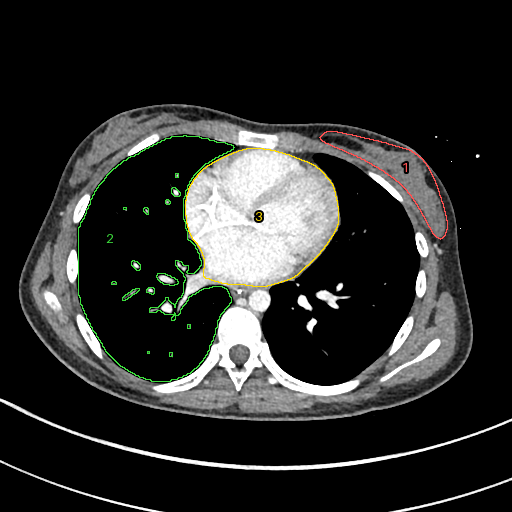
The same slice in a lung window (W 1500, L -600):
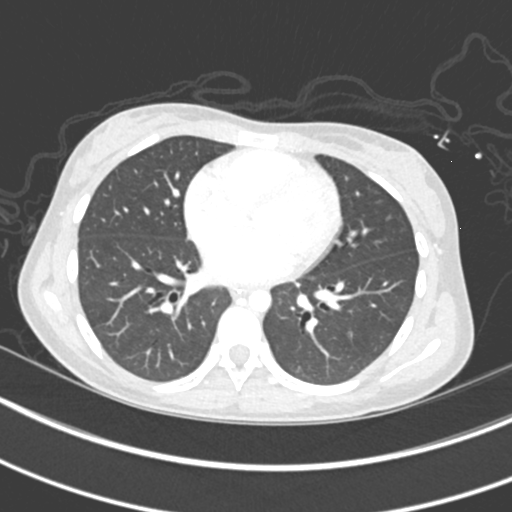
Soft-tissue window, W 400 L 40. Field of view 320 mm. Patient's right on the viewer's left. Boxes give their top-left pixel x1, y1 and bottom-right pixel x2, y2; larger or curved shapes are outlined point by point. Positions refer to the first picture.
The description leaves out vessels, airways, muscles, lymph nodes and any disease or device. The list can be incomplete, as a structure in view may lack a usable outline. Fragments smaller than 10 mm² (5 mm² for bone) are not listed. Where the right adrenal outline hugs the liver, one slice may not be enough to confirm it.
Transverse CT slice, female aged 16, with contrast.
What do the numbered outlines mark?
1: left breast
2: right lung
3: heart
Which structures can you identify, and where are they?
[{"structure": "spinal canal", "location": ["x1=229 y1=345 x2=249 y2=363"]},
{"structure": "right lung", "location": ["outline [183, 135, 225, 142, 234, 147, 206, 163, 193, 176, 185, 191, 183, 218, 187, 238, 195, 245, 201, 265, 194, 273, 187, 273, 188, 266, 176, 260, 175, 264, 185, 277, 181, 297, 175, 307, 166, 297, 158, 307, 151, 307, 149, 311, 160, 310, 177, 315, 189, 296, 212, 286, 226, 288, 231, 302, 220, 315, 209, 350, 196, 368, 177, 379, 151, 381, 120, 366, 105, 351, 86, 318, 78, 295, 78, 227, 94, 191, 113, 168, 165, 138] with a hole [158, 273, 169, 275, 178, 282, 164, 284, 157, 278]"], "area": "about 97.3 cm² on this slice"},
{"structure": "left lung", "location": ["outline [318, 154, 333, 156, 353, 165, 392, 196, 411, 224, 419, 255, 413, 300, 391, 342, 357, 374, 329, 385, 303, 381, 285, 371, 274, 358, 262, 329, 262, 320, 272, 303, 270, 289, 285, 282, 299, 286, 297, 279, 336, 241, 342, 224, 336, 186, 316, 161] with a hole [339, 281, 344, 286, 337, 293, 350, 297, 339, 300, 340, 308, 334, 310, 317, 299, 314, 293, 320, 288, 334, 291] with a hole [300, 293, 312, 304, 311, 312, 295, 301] with a hole [312, 316, 318, 322, 311, 334, 305, 329, 305, 323]"], "area": "about 78.7 cm² on this slice"},
{"structure": "heart", "location": ["outline [246, 148, 275, 150, 315, 165, 332, 183, 338, 206, 337, 227, 320, 253, 294, 277, 267, 286, 227, 284, 205, 278, 202, 253, 186, 223, 185, 200, 193, 179, 212, 162]"], "area": "about 65.6 cm² on this slice"},
{"structure": "esophagus", "location": ["x1=231 y1=286 x2=251 y2=297"]},
{"structure": "right breast", "location": ["outline [142, 111, 175, 112, 185, 116, 188, 120, 161, 125, 144, 133, 101, 160, 78, 185, 71, 185, 68, 181, 68, 175, 72, 163, 94, 132, 119, 116]"], "area": "about 11.8 cm² on this slice"},
{"structure": "left breast", "location": ["outline [326, 131, 337, 131, 386, 142, 409, 149, 421, 157, 435, 180, 443, 203, 447, 220, 445, 235, 440, 239, 432, 233, 411, 196, 392, 177, 363, 159, 322, 141, 319, 137]"], "area": "about 16.3 cm² on this slice"},
{"structure": "skeleton", "location": ["x1=44 y1=292 x2=59 y2=308", "x1=66 y1=250 x2=77 y2=281", "outline [86, 194, 89, 196, 87, 205, 80, 219, 75, 222, 73, 220, 75, 207, 82, 197]", "outline [78, 315, 80, 315, 85, 320, 96, 338, 101, 351, 101, 357, 98, 356, 92, 350, 82, 335, 77, 322]", "outline [154, 134, 156, 134, 158, 137, 154, 142, 132, 154, 128, 154, 128, 152, 134, 146]", "outline [234, 307, 248, 310, 255, 316, 259, 325, 259, 340, 267, 345, 275, 363, 293, 378, 317, 386, 334, 386, 354, 380, 357, 380, 357, 385, 339, 394, 308, 394, 291, 389, 277, 380, 271, 383, 269, 380, 274, 376, 263, 362, 260, 366, 252, 368, 237, 390, 228, 370, 219, 364, 222, 358, 219, 354, 213, 366, 190, 388, 176, 392, 156, 390, 155, 386, 180, 380, 201, 366, 212, 346, 220, 341, 218, 329, 223, 315] with a hole [237, 343, 250, 349, 250, 356, 244, 364, 246, 368, 244, 372, 233, 372, 230, 369, 234, 364, 229, 358, 228, 350]", "x1=238 y1=131 x2=277 y2=148", "outline [370, 172, 382, 177, 396, 190, 402, 199, 399, 200, 392, 195, 370, 175]", "outline [436, 338, 440, 341, 440, 344, 435, 351, 423, 359, 403, 367, 387, 379, 383, 381, 381, 380, 384, 376, 396, 368, 410, 362, 417, 357, 426, 346]", "outline [409, 317, 411, 317, 413, 320, 410, 332, 403, 343, 393, 353, 390, 354, 390, 350, 396, 335, 404, 322]", "x1=416 y1=232 x2=428 y2=256", "x1=416 y1=270 x2=426 y2=296"]},
{"structure": "outer skin contour", "location": ["outline [156, 104, 192, 104, 274, 125, 327, 122, 355, 126, 396, 140, 416, 152, 443, 185, 455, 216, 459, 263, 473, 328, 471, 347, 462, 365, 444, 383, 412, 401, 349, 419, 322, 423, 213, 421, 153, 411, 111, 397, 69, 369, 42, 342, 28, 322, 18, 293, 20, 275, 62, 173, 80, 143, 113, 116]"]}]